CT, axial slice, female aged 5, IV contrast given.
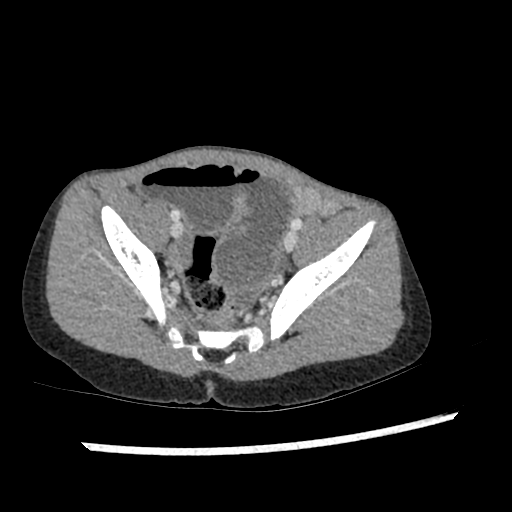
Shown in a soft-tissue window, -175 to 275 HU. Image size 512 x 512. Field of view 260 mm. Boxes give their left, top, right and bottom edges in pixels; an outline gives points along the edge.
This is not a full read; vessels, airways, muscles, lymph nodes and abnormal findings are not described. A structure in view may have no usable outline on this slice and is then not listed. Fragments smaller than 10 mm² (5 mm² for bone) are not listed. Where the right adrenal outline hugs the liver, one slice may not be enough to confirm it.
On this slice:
| Structure | Location |
|---|---|
| Small intestine | outline (215, 161) (236, 161) (255, 166) (296, 185) (310, 186) (343, 206) (329, 218) (315, 215) (296, 217) (289, 222) (282, 244) (283, 262) (279, 272) (243, 313) (240, 313) (236, 300) (214, 269) (218, 235) (204, 231) (192, 233) (187, 261) (178, 276) (168, 263) (167, 248) (183, 231) (181, 213) (169, 203) (140, 195) (134, 185) (139, 176) (160, 166) |
| Large intestine | outline (195, 233) (217, 236) (212, 262) (213, 271) (233, 298) (238, 309) (237, 322) (231, 326) (227, 324) (226, 316) (221, 313) (200, 314) (194, 312) (184, 294) (182, 278) (187, 267) (192, 238) |
| Rectum | left=205, top=314, right=226, bottom=326 |
| Bones | outline (104, 206) (109, 206) (154, 255) (159, 269) (159, 285) (165, 311) (165, 319) (162, 323) (157, 319) (108, 243) (101, 218) (101, 210); left=168, top=328, right=183, bottom=348; left=190, top=346, right=202, bottom=360; outline (254, 327) (260, 330) (263, 339) (263, 343) (255, 351) (250, 351) (250, 339) (246, 334) (237, 336) (224, 347) (206, 346) (200, 341) (200, 337) (198, 334) (198, 332) (200, 331) (237, 332) (240, 330) (245, 330); left=225, top=354, right=235, bottom=363; outline (370, 221) (374, 222) (371, 233) (353, 263) (304, 309) (281, 335) (272, 339) (270, 329) (272, 310) (286, 284) (302, 268) (334, 251) |
| Skin surface | outline (197, 146) (229, 147) (266, 154) (327, 184) (384, 205) (399, 226) (427, 300) (430, 334) (422, 354) (409, 366) (376, 383) (317, 403) (299, 407) (232, 410) (212, 404) (150, 405) (113, 397) (90, 385) (40, 347) (26, 325) (22, 287) (36, 234) (57, 195) (85, 172) (142, 164) |